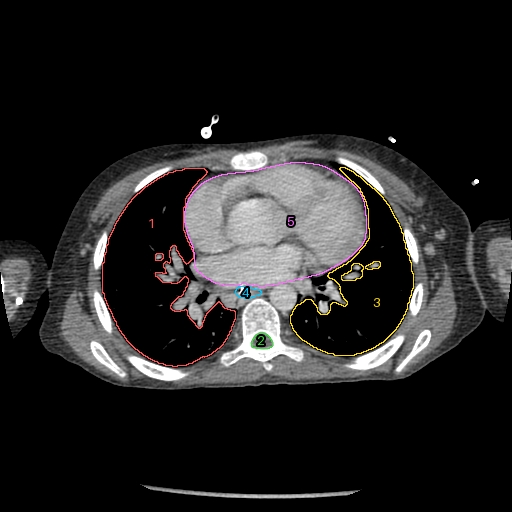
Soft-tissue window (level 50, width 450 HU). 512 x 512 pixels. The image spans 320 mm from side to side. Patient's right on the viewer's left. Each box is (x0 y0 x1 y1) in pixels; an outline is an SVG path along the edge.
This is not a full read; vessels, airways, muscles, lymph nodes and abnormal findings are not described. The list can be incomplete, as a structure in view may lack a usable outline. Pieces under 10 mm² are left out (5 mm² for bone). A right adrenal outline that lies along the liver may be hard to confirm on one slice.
Pediatric CT, axial slice, boy aged 12, with intravenous and oral contrast.
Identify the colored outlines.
1: right lung
2: spinal canal
3: left lung
4: esophagus
5: heart
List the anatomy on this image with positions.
- Spinal canal: outline M258 333L267 334L272 341V346L269 348L252 347V339Z
- Right lung: outline M184 168H204L207 171L186 197L183 208V229L193 258L186 264L173 245L169 251L170 262L163 264L166 273L156 272L155 275L163 282L172 283L184 276L188 278L183 294L170 307L175 311L186 309L199 328L206 313L218 301L235 311V319L223 344L211 354L186 365L172 366L143 355L121 333L102 292V263L108 238L131 199L157 178Z
- Left lung: outline M340 167L360 176L389 205L403 233L413 273L407 309L396 329L375 347L354 355H334L317 349L302 340L290 323L293 309L305 299H311L321 314L329 311L332 302L344 306L347 303L339 285L327 275L349 261L369 237L364 197Z with a hole M374 261L380 263L377 268L365 267Z with a hole M354 263L363 267L362 275L354 280H343L341 276L350 271Z
- Heart: outline M290 162L325 166L357 188L363 198L366 215L362 245L347 259L322 273L273 285H223L203 276L194 267L193 248L184 222L186 203L192 192L204 181L221 174Z
- Esophagus: outline M239 286H249L260 290L261 293L250 298L239 297L235 293L236 288Z
- Skeleton: outline M93 341L97 342L104 349L107 355L119 368V372L123 373L124 375L122 376L118 374L100 362L94 356L90 347V344Z; outline M104 234L106 235V240L103 256L100 264L96 268L94 265V254L98 242Z; outline M95 292H97L100 295L109 315L111 323L110 331H107L104 328L98 317L94 305Z; outline M131 356H135L159 366L177 370L185 375L173 380H164L151 377L140 371L130 361L129 358Z; outline M164 168L168 169L153 178L136 191L135 190L136 186L143 179L150 174Z; outline M256 299L267 302L275 310L279 321L280 341L285 346L294 348L297 352L300 351L302 357L299 360L284 353H279L265 362L271 365L269 369L264 367L262 361L246 356L228 365L222 363V356L232 352L242 343L244 339L242 315L246 307Z with a hole M260 331L265 332L272 339V346L265 349H257L251 346V339Z; outline M252 152H259L264 155L265 163L262 166L252 169H241L235 168L233 166L232 159L235 156L239 154L245 155Z; outline M340 158L352 162L368 172L378 182L383 192L378 190L357 171L342 163L339 159Z; outline M398 336L403 337L400 345L384 362L367 369H356L349 367L350 365L354 364L359 357L380 348Z; outline M424 330H428L430 333V339L427 345L414 355L399 371H397L396 369L412 351L418 336Z; (404 230 418 262); outline M419 284L422 287V301L418 311L414 315L410 309V302L414 290Z
- Outer skin contour: outline M304 134H341L387 144L420 168L473 222L498 220L510 224V298L502 312L483 320L454 347L419 370L398 379L188 389H151L110 383L49 350L34 321L20 327L11 323L1 299V240H23L46 254L50 253L83 192L114 162L134 152L166 144L197 140L254 142Z